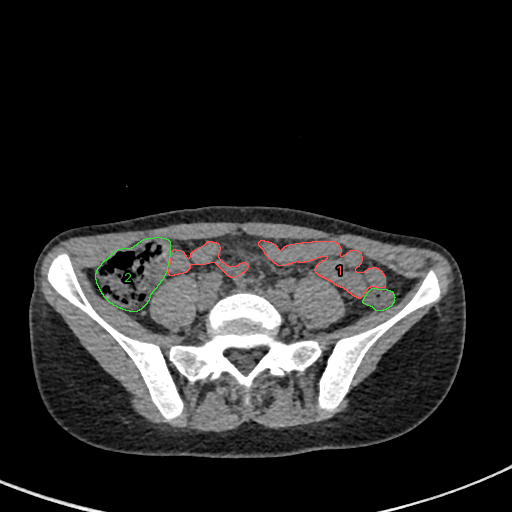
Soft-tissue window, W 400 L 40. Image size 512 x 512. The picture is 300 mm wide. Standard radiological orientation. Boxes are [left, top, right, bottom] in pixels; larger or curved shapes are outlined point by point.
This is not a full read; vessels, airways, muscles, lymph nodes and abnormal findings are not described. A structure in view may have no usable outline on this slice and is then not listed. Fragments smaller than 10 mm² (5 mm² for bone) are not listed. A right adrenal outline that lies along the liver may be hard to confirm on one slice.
Axial CT, 14-year-old girl.
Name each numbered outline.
1: small intestine
2: large intestine
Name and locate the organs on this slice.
- Large intestine: outline 154,237 166,238 170,241 170,256 163,279 141,309 129,311 113,305 103,296 96,283 97,268 115,250 130,248 143,239; [362, 288, 395, 310]
- Small intestine: outline 208,241 216,242 219,244 220,250 218,256 224,263 229,266 235,266 239,263 245,262 248,265 247,269 235,277 230,277 214,262 210,262 205,264 191,264 190,268 186,272 174,275 168,274 171,251 173,249 183,251 188,258 192,251; outline 260,240 271,242 280,250 286,245 295,243 335,241 341,248 341,256 350,250 357,250 361,253 361,263 355,269 357,272 363,272 372,267 381,270 385,276 385,286 371,286 358,298 315,272 316,265 326,256 304,262 296,261 277,265 267,257 258,245
- Bones: outline 63,254 69,258 77,282 88,303 108,325 130,339 153,344 159,348 182,403 178,415 171,418 164,416 154,403 138,367 118,341 50,283 49,269 53,261; outline 228,334 238,336 265,334 274,342 286,346 313,341 317,343 320,352 302,370 293,368 287,371 281,368 283,372 281,375 273,374 266,367 253,377 248,386 240,383 226,370 221,371 215,378 212,377 212,371 205,377 192,381 170,358 170,351 175,346 202,347 216,336 with a hole 258,343 267,343 271,348 246,377 222,355 222,350 228,346 251,346; [210, 294, 280, 329]; outline 431,271 437,279 439,288 437,298 407,313 382,333 363,355 347,391 337,405 330,409 322,407 319,401 320,381 336,344 344,338 373,329 395,316 414,297
- Skin surface: outline 206,206 273,206 303,210 376,230 424,238 444,248 457,264 463,282 465,336 457,373 439,405 414,428 387,441 281,457 220,459 120,453 83,442 62,428 42,401 30,354 28,311 34,268 41,252 52,239 73,228